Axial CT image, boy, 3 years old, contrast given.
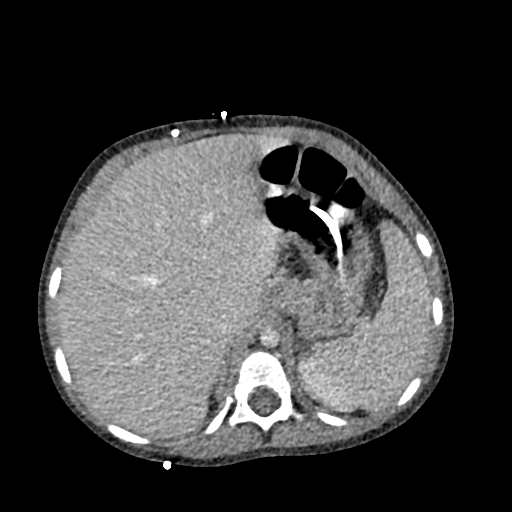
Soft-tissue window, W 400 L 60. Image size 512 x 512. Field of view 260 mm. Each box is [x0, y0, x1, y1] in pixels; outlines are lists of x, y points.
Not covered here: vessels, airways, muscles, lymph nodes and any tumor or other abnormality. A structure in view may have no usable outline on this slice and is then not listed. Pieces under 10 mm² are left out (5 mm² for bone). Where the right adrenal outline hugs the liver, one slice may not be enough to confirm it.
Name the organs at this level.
Spinal canal, liver, spleen, stomach, pancreas, large intestine and left kidney.
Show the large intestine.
Outline 290,142 313,144 336,155 365,189 365,207 354,213 298,188 261,190 257,176 260,160 273,149; 12.1 cm².
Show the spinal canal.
Outline 260,386 265,386 273,389 280,399 278,407 271,413 265,415 257,413 248,404 248,396 250,392 253,389.
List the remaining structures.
- Liver: outline 234,133 268,135 288,141 268,150 256,166 260,191 258,206 281,244 281,255 261,301 217,373 199,428 186,435 168,438 140,435 101,415 83,396 70,372 57,319 57,295 64,262 79,228 125,168 173,146; 125.1 cm²
- Spleen: outline 386,219 401,228 421,258 430,297 432,329 425,357 406,387 384,408 370,411 328,380 312,358 310,349 318,343 354,334 379,309 388,282 378,226; 28.9 cm²
- Stomach: outline 277,189 313,194 354,215 368,231 374,247 373,272 364,303 354,322 342,312 326,282 310,268 302,251 280,239 266,219 260,197 264,192; 20.8 cm²
- Pancreas: outline 307,278 317,278 324,283 330,297 351,324 355,324 361,318 365,324 357,330 343,335 311,340 301,339 296,328 295,318 279,309 274,292 284,280; 8.5 cm²
- Left kidney: outline 306,354 312,359 323,376 356,405 355,408 345,411 330,409 316,402 304,390 300,384 298,376 298,365 300,357; 4.0 cm²
- Bones: [49, 268, 61, 296]; [55, 348, 70, 382]; [109, 425, 147, 443]; outline 228,396 232,400 226,410 221,423 215,430 210,433 207,433 206,430 208,426 224,408; outline 256,352 267,353 278,361 290,387 289,398 292,413 286,419 274,421 267,429 251,420 239,421 233,425 230,424 230,418 238,404 234,391 239,382 242,363 with a hole 260,384 272,387 282,399 281,406 267,417 255,414 247,404 247,395 254,386; [318, 412, 345, 425]; [398, 378, 419, 404]; [416, 234, 431, 256]; [432, 298, 442, 324]
- Skin surface: outline 241,114 299,116 325,122 358,140 392,173 423,211 441,245 453,297 451,347 441,377 425,402 402,424 371,441 328,453 264,457 219,466 157,463 128,454 101,439 76,417 59,395 44,360 38,330 38,288 42,266 70,193 87,166 102,151 151,127